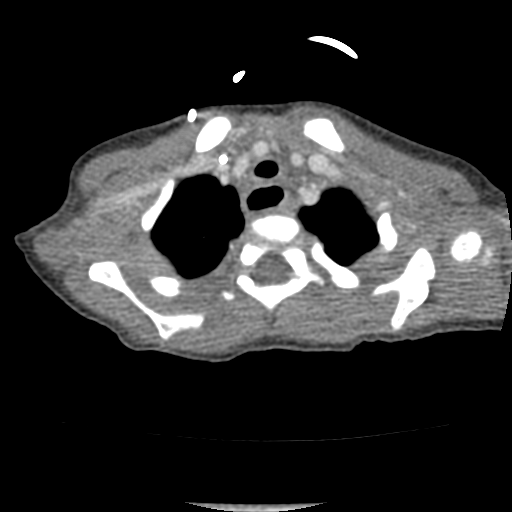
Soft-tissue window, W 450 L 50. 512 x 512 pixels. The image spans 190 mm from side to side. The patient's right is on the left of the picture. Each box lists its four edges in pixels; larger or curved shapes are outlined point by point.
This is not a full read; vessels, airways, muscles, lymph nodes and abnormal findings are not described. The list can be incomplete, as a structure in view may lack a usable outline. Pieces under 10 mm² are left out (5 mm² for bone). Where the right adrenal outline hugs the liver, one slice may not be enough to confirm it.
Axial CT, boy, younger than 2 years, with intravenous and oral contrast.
Structures:
- Right lung: outline (199, 175) (212, 177) (222, 187) (234, 189) (243, 226) (228, 241) (224, 254) (212, 269) (198, 276) (186, 277) (156, 246) (152, 231) (179, 186)
- Esophagus: left=243, top=182, right=291, bottom=214
- Spinal canal: left=253, top=252, right=287, bottom=283
- Left lung: outline (333, 188) (346, 189) (359, 201) (378, 235) (378, 240) (371, 249) (346, 265) (334, 261) (326, 253) (324, 244) (304, 226) (299, 217) (304, 207) (314, 205) (326, 191)
- Bones: outline (108, 261) (115, 263) (125, 284) (134, 296) (150, 310) (163, 316) (200, 315) (202, 317) (201, 323) (197, 327) (189, 326) (180, 328) (166, 338) (163, 338) (153, 320) (128, 296) (115, 288) (90, 278) (89, 269) (94, 263); outline (168, 180) (173, 181) (170, 196) (157, 215) (151, 227) (145, 229) (142, 227) (142, 217) (155, 204); left=152, top=276, right=178, bottom=296; left=195, top=116, right=231, bottom=152; outline (294, 247) (303, 252) (308, 269) (314, 277) (298, 291) (286, 296) (270, 308) (243, 290) (237, 283) (237, 279) (240, 275) (246, 275) (256, 286) (259, 287) (285, 284) (296, 276) (294, 269) (282, 253) (287, 249); left=240, top=243, right=266, bottom=265; left=252, top=215, right=298, bottom=241; left=304, top=118, right=343, bottom=151; outline (315, 243) (318, 243) (321, 246) (321, 249) (324, 254) (331, 261) (350, 271) (356, 277) (357, 284) (350, 288) (345, 288) (337, 285) (334, 282) (330, 272) (323, 265) (314, 259) (311, 253) (311, 249); outline (420, 248) (424, 248) (431, 256) (434, 265) (434, 276) (426, 281) (428, 292) (424, 300) (405, 317) (398, 328) (394, 328) (391, 324) (391, 319) (399, 301) (399, 293) (396, 290) (389, 290) (377, 294) (375, 290) (377, 287) (397, 279) (404, 272) (414, 253); left=377, top=212, right=396, bottom=250; left=451, top=231, right=481, bottom=261
- Skin surface: outline (285, 101) (318, 101) (345, 108) (403, 136) (454, 155) (489, 179) (510, 204) (510, 209) (506, 208) (511, 229) (511, 274) (506, 304) (510, 303) (510, 308) (497, 323) (480, 330) (370, 343) (339, 351) (271, 350) (219, 361) (194, 360) (127, 345) (64, 303) (26, 261) (22, 250) (24, 235) (57, 206) (74, 166) (94, 146) (127, 131) (201, 107)